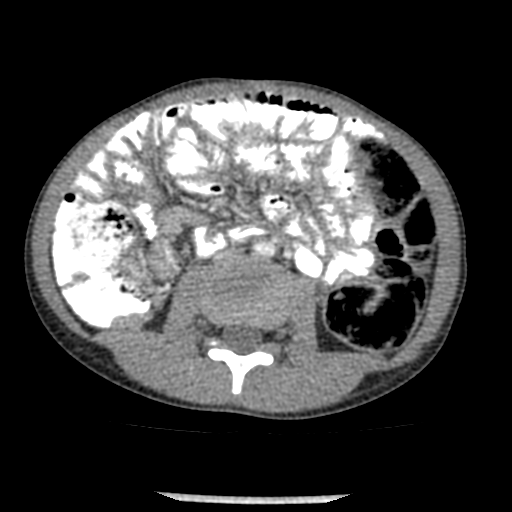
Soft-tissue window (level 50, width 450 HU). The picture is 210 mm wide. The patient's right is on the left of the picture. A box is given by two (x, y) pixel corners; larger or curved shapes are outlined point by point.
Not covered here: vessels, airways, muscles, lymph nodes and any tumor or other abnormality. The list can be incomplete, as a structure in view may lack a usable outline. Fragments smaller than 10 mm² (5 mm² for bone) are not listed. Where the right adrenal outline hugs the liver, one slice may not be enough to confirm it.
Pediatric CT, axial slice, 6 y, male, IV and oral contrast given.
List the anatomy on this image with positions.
The small intestine is at outline (237, 88) (274, 90) (327, 104) (365, 120) (379, 131) (381, 137) (361, 133) (353, 140) (357, 167) (375, 216) (369, 235) (373, 264) (363, 274) (336, 283) (319, 281) (297, 268) (293, 252) (281, 236) (268, 233) (220, 249) (203, 259) (192, 257) (174, 279) (163, 281) (151, 268) (146, 239) (131, 207) (110, 196) (70, 187) (74, 177) (100, 147) (142, 112) (163, 104). Large intestine: outline (72, 189) (117, 200) (133, 215) (152, 277) (170, 287) (163, 308) (142, 325) (123, 330) (94, 327) (83, 321) (64, 300) (54, 272) (52, 237) (59, 206); outline (361, 137) (385, 142) (404, 156) (429, 197) (437, 228) (425, 311) (410, 338) (398, 349) (386, 353) (349, 347) (331, 333) (322, 319) (326, 292) (338, 284) (367, 274) (376, 261) (372, 233) (378, 223) (378, 215) (356, 157). Bones at outline (212, 348) (227, 349) (237, 355) (247, 355) (257, 351) (262, 351) (270, 354) (273, 358) (273, 361) (269, 365) (258, 364) (249, 369) (243, 377) (240, 392) (235, 394) (232, 392) (232, 372) (223, 360) (214, 360) (208, 355) (209, 350). Skin surface: outline (207, 77) (295, 82) (337, 92) (408, 133) (430, 154) (446, 176) (464, 223) (467, 254) (465, 286) (443, 344) (417, 374) (397, 388) (357, 407) (302, 420) (271, 420) (191, 410) (155, 401) (105, 379) (69, 354) (43, 324) (28, 290) (24, 248) (32, 209) (48, 177) (65, 154) (108, 117) (166, 88).